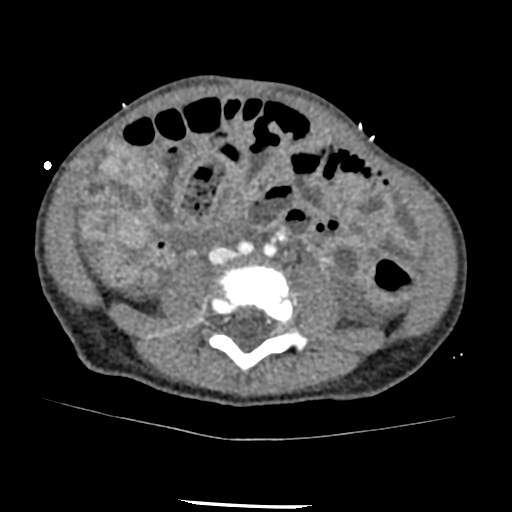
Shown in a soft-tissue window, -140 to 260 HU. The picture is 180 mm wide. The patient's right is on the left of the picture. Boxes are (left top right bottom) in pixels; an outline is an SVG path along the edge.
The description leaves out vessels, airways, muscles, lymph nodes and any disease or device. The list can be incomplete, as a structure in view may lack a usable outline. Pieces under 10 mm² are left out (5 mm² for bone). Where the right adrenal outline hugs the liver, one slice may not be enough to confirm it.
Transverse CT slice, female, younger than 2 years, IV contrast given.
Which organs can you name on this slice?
Small intestine and large intestine.
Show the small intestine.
Outline M213 94L258 95L287 103L396 178L413 199L425 224L426 241L419 269L386 250L371 261L361 285H349L323 270L293 237L282 231L270 230L215 245L202 260L176 274L154 299L132 301L123 292L139 287L152 266L170 258L173 246L168 237L155 234L146 225L124 224L101 243L94 275L84 249L79 217L80 188L87 168L110 138L136 116Z with a hole M227 139L244 148L247 157L245 171L232 188L217 197L210 222L204 228L188 230L177 215L181 179L199 154Z.
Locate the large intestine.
Outline M125 226L147 228L155 237L168 240L170 249L164 261L155 263L146 270L139 285L121 289L110 284L102 276L100 253L102 246L113 238L120 228Z; outline M224 142H232L240 147L245 159L241 174L233 185L217 194L206 224L197 228H189L183 224L179 214V194L182 182L200 156Z; outline M384 253L393 255L417 275L415 294L409 303L391 319L378 315L369 306L365 294V279L368 270L376 258Z.
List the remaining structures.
- Bones: outline M289 333H296L300 335L304 340L303 345L299 347L296 345H291L280 352L268 354L247 368L239 366L225 352L214 347L210 342L213 336L219 334L223 335L228 337L243 352L248 353L270 338Z; outline M253 266L269 268L283 277L287 286V299L291 306V314L287 320L276 319L252 304L239 305L227 312L216 309L215 303L227 298L223 284L225 276L233 270Z
- Skin surface: outline M196 76H223L281 84L317 95L342 110L385 149L421 173L448 202L461 227L466 248L463 304L445 341L409 376L379 393L360 399L232 406L174 395L102 373L89 367L78 356L46 299L35 262L36 219L48 184L70 151L100 124L146 94L169 83Z